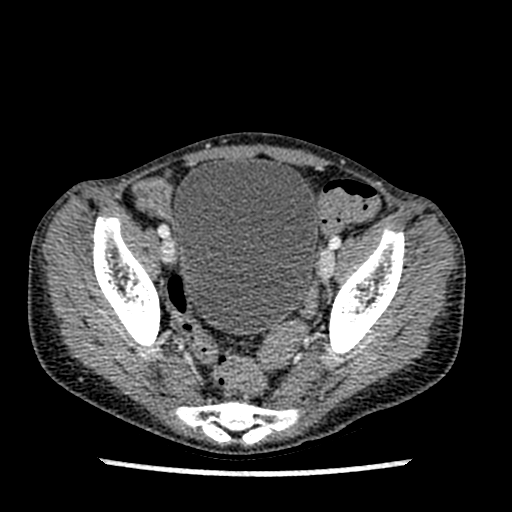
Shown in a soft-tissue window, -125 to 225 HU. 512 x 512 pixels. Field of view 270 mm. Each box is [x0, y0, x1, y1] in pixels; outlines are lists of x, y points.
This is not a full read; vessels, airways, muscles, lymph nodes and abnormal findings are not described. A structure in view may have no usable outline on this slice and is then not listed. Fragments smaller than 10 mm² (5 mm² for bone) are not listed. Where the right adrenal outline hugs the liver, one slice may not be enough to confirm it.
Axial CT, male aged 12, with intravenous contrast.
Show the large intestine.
Outline 170,268 175,269 179,273 187,293 191,311 205,333 210,336 217,345 215,355 207,365 202,365 196,361 176,328 176,316 168,304 165,291 166,276; outline 314,277 317,279 319,290 317,308 307,321 301,343 291,361 282,369 271,373 258,359 260,346 274,329 294,319; outline 330,177 350,177 373,187 377,191 379,198 377,212 374,217 368,221 351,223 337,234 323,235 319,222 318,194 322,181.
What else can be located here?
- Small intestine: outline 167,168 171,169 169,174 169,180 172,188 169,203 169,210 172,218 171,227 165,221 148,217 139,212 135,208 135,199 131,191 131,184 133,182 152,176 162,176
- Urinary bladder: outline 230,159 268,160 295,170 307,182 316,207 313,266 303,297 288,315 272,327 245,335 227,333 214,327 196,310 182,275 174,224 175,197 187,175 202,164
- Rectum: outline 223,354 239,354 254,360 265,374 266,386 264,390 254,396 239,396 219,389 212,379 211,367 216,357
- Bones: outline 99,217 118,220 123,242 147,274 157,294 159,325 150,345 142,345 133,338 98,283 94,269 93,235; outline 236,402 268,410 294,410 296,411 296,418 283,429 276,430 271,428 269,433 252,443 245,442 243,436 251,430 260,428 263,425 261,423 255,422 242,429 231,429 215,419 210,420 208,422 210,424 222,430 230,438 227,441 221,442 210,437 201,425 192,426 188,424 176,412 182,407 197,408 with a hole 200,410 215,410 221,413 218,419 211,416 204,422 195,418 195,415 with a hole 253,413 274,414 281,421 267,425 259,419 254,421 251,417; outline 385,230 396,234 400,232 404,239 401,272 396,290 370,330 347,351 336,352 331,348 329,336 331,311 336,296 349,277 378,247
- Skin surface: outline 236,132 282,134 317,144 346,156 404,190 426,198 452,225 465,260 460,344 451,367 440,380 412,399 370,415 332,435 253,457 226,457 198,451 134,427 78,399 56,383 41,366 32,346 27,318 32,238 44,214 66,191 81,182 127,172 188,144